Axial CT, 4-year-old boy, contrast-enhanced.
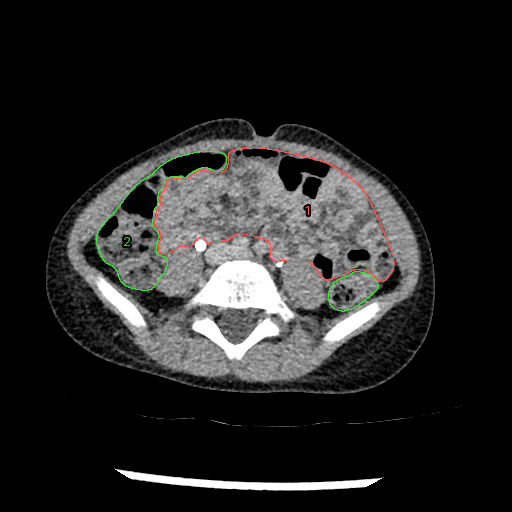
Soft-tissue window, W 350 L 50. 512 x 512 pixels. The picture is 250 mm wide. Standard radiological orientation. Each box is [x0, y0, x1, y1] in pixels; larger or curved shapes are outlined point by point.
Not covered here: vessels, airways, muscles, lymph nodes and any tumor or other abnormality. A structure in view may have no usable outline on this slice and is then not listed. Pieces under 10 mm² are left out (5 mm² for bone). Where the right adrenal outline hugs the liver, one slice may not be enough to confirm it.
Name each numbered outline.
1: small intestine
2: large intestine
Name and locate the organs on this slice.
Large intestine: outline 199,151 224,153 224,168 217,172 202,167 186,177 165,179 158,193 152,220 159,235 156,252 167,260 165,271 151,289 141,290 124,285 116,270 100,256 96,244 98,230 129,191 160,165 177,156; [328, 271, 378, 311]
Small intestine: outline 246,147 314,158 334,166 354,180 369,199 391,249 394,264 389,276 380,281 367,271 355,269 326,280 309,261 274,261 267,241 240,233 208,245 200,237 190,247 180,246 169,253 160,253 160,233 154,220 166,181 186,179 203,169 220,173 227,166 228,153
Skeleton: outline 100,278 108,283 136,308 144,322 143,325 133,324 102,293 97,283; outline 206,318 211,320 217,326 225,339 234,345 240,344 244,341 255,328 266,319 269,319 277,326 278,332 275,335 265,336 261,338 248,348 239,359 236,357 230,358 219,345 207,336 196,331 192,327 195,321; outline 235,260 247,260 262,266 268,273 279,298 292,315 284,319 279,312 269,313 264,308 224,307 194,302 194,298 215,271 227,261; outline 373,303 377,304 378,309 372,317 338,340 331,341 325,339 326,335 338,323
Outer skin contour: outline 216,119 241,120 262,132 287,125 315,129 385,174 409,201 423,226 431,250 433,311 420,347 391,378 368,389 342,394 206,389 102,359 75,342 58,322 48,300 45,275 50,243 65,213 94,183 123,162 188,128